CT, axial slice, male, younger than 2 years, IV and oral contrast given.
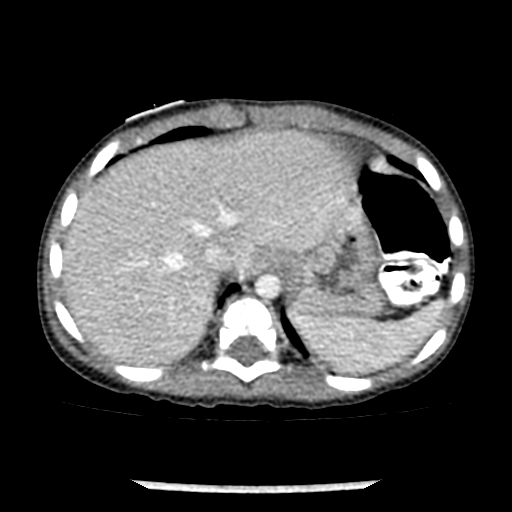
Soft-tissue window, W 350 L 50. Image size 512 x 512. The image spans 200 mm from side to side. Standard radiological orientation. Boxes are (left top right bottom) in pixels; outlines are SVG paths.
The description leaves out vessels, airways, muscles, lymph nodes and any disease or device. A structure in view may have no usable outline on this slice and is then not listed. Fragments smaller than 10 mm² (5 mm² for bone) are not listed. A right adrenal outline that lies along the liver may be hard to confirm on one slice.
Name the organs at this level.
Spinal canal, right lung, esophagus, liver, spleen, stomach and large intestine.
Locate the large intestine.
Outline M365 164L401 172L418 180L438 205L447 224L452 248L449 268L436 291L408 307L391 305L378 279V251L368 220L357 200L358 179Z.
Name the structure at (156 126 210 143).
Right lung.
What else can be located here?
- Spinal canal: (234 339 261 363)
- Esophagus: (247 252 278 272)
- Liver: outline M276 129L298 130L319 136L340 148L351 160L355 190L326 235L305 251L255 244L247 254L238 256L218 243L207 245L202 256L217 271L219 278L207 298L204 333L197 344L178 360L168 364L127 363L98 350L69 309L63 277V255L68 234L78 205L90 186L118 162L149 147Z
- Spleen: outline M438 298L443 299V307L426 338L404 358L379 369L348 371L329 365L314 351L295 322L296 315L400 320Z
- Stomach: outline M351 207L361 213L367 226L374 256L372 277L383 299V307L372 314L337 309H304L298 300L300 264L318 254L342 213Z
- Skeleton: (50 244 62 277); (56 302 81 340); (61 194 77 225); (90 142 117 174); (116 366 161 381); outline M221 356L234 359L244 367H249L258 361L264 360L275 362L278 364L279 367L274 371L261 373L254 378L246 381L228 370L213 367L212 365Z; (220 298 275 351); (326 376 370 390); (413 330 445 363); (418 158 440 189); (449 216 462 244); (451 273 464 302)
- Outer skin contour: outline M213 98L308 99L338 104L393 124L414 137L435 157L457 191L467 217L474 254V282L459 335L434 369L405 387L343 408L202 409L110 391L78 375L56 355L40 320L36 269L44 223L62 183L100 139L128 118L163 104Z